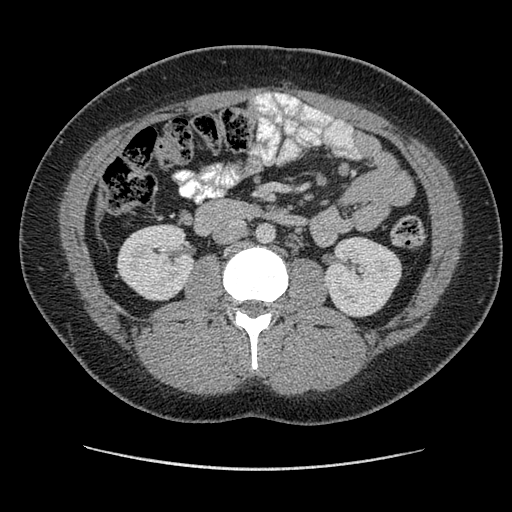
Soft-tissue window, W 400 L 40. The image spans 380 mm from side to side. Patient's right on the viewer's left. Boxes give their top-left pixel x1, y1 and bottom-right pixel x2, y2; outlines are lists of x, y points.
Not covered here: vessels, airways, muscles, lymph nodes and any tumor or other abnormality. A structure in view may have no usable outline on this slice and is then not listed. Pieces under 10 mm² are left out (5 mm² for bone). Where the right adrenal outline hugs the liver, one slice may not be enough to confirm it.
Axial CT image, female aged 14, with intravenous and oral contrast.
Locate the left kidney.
Outline [352, 237, 362, 237, 382, 244, 402, 266, 401, 276, 383, 305, 370, 314, 357, 317, 346, 315, 337, 309, 325, 278, 327, 268, 339, 261, 335, 253, 337, 245].
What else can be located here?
Spinal canal: x1=242 y1=300 x2=265 y2=316
Duodenum: outline [218, 199, 248, 202, 266, 210, 300, 215, 307, 220, 300, 225, 289, 226, 264, 218, 229, 218, 217, 223, 207, 234, 199, 234, 195, 228, 195, 215, 197, 210, 202, 205]
Small intestine: outline [269, 93, 291, 95, 319, 112, 374, 137, 411, 177, 415, 185, 413, 198, 391, 210, 370, 231, 341, 233, 326, 247, 313, 243, 312, 216, 333, 206, 341, 210, 347, 186, 370, 167, 363, 159, 340, 159, 329, 150, 316, 146, 286, 163, 251, 175, 221, 197, 198, 202, 184, 199, 172, 179, 174, 172, 193, 171, 200, 165, 239, 166, 250, 147, 256, 122, 256, 114, 249, 103]
Large intestine: outline [232, 105, 250, 112, 255, 120, 245, 151, 234, 151, 226, 143, 220, 154, 215, 155, 195, 131, 190, 165, 162, 169, 155, 161, 151, 166, 155, 182, 153, 196, 144, 204, 126, 211, 107, 212, 102, 174, 119, 147, 134, 132, 160, 120]; x1=391 y1=214 x2=424 y2=246
Right kidney: outline [156, 224, 176, 226, 181, 228, 185, 235, 181, 241, 165, 248, 166, 257, 185, 254, 193, 259, 191, 271, 184, 283, 172, 296, 164, 300, 149, 299, 137, 294, 121, 278, 116, 268, 118, 252, 123, 242, 136, 230]
Skeleton: outline [252, 247, 263, 247, 270, 250, 281, 259, 285, 266, 287, 286, 271, 302, 257, 299, 240, 301, 232, 297, 224, 287, 223, 276, 229, 261, 242, 250]; outline [239, 311, 250, 318, 256, 318, 260, 315, 267, 313, 271, 315, 268, 326, 260, 331, 257, 336, 257, 367, 255, 369, 252, 367, 250, 336, 243, 327, 235, 323, 235, 318, 237, 312]
Outer skin contour: outline [232, 44, 322, 50, 356, 58, 391, 73, 421, 92, 452, 121, 477, 157, 493, 193, 501, 229, 501, 271, 495, 297, 484, 320, 462, 348, 429, 379, 394, 402, 361, 417, 321, 425, 297, 425, 261, 417, 186, 423, 147, 413, 114, 395, 84, 369, 44, 319, 24, 281, 19, 250, 24, 201, 42, 157, 70, 119, 106, 88, 149, 64, 189, 50]